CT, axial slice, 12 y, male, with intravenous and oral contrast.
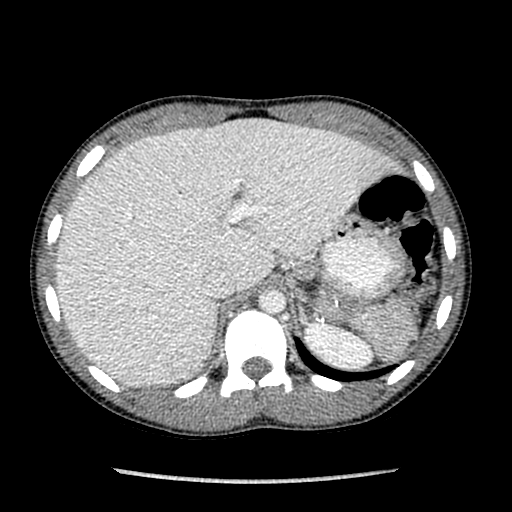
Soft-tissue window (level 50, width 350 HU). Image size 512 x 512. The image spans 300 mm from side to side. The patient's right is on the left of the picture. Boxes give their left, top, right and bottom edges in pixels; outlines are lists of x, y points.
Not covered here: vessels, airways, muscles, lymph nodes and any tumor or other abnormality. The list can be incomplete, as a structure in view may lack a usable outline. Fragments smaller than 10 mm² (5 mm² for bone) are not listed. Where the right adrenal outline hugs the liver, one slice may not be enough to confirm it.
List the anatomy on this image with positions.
- Liver: outline (248, 118) (264, 118) (345, 134) (387, 156) (411, 174) (384, 173) (364, 187) (324, 237) (307, 266) (297, 270) (275, 269) (258, 283) (222, 300) (217, 305) (209, 353) (197, 372) (165, 385) (135, 387) (125, 384) (92, 360) (75, 342) (64, 323) (56, 256) (70, 206) (91, 174) (108, 157) (136, 140)
- Spinal canal: left=242, top=357, right=269, bottom=377
- Left adrenal gland: left=298, top=303, right=308, bottom=326
- Left lung: outline (300, 345) (314, 359) (332, 370) (349, 374) (370, 373) (372, 375) (357, 379) (335, 379) (327, 375) (323, 375) (314, 370) (305, 362) (299, 351)
- Left kidney: left=304, top=322, right=372, bottom=368
- Stomach: outline (351, 213) (394, 237) (407, 263) (407, 271) (387, 295) (360, 303) (343, 320) (330, 321) (316, 307) (320, 288) (319, 254) (325, 241)
- Pancreas: outline (394, 294) (399, 294) (413, 309) (419, 320) (419, 331) (391, 359) (379, 360) (372, 344) (350, 326) (349, 320) (356, 310) (380, 304)
- Large intestine: outline (394, 174) (407, 176) (420, 187) (435, 230) (435, 289) (431, 298) (420, 303) (410, 300) (402, 292) (411, 264) (396, 236) (389, 228) (363, 217) (355, 205) (356, 199) (368, 186)
- Skeleton: left=46, top=287, right=59, bottom=319; left=48, top=215, right=61, bottom=241; outline (97, 146) (100, 146) (103, 149) (101, 157) (91, 169) (86, 173) (80, 175) (78, 173) (78, 167) (80, 163) (86, 155); outline (93, 366) (101, 370) (113, 380) (118, 388) (116, 391) (106, 387) (92, 375) (90, 372) (90, 368); outline (200, 377) (202, 377) (205, 380) (205, 382) (198, 392) (187, 397) (179, 397) (176, 394) (176, 391) (179, 388); outline (246, 311) (266, 314) (281, 326) (285, 337) (283, 367) (290, 381) (289, 390) (283, 383) (278, 385) (259, 383) (272, 370) (273, 365) (264, 357) (256, 355) (246, 359) (240, 366) (243, 373) (253, 381) (253, 387) (234, 390) (227, 396) (221, 393) (223, 382) (228, 375) (228, 360) (224, 348) (226, 333) (230, 323); left=313, top=376, right=340, bottom=391; left=388, top=361, right=413, bottom=383; outline (416, 162) (419, 163) (431, 177) (433, 181) (432, 189) (425, 188) (416, 176) (414, 170) (414, 164); left=436, top=297, right=451, bottom=326; left=444, top=229, right=455, bottom=257
- Outer skin contour: outline (187, 94) (228, 98) (326, 94) (358, 100) (384, 112) (404, 127) (442, 171) (467, 228) (471, 253) (469, 300) (461, 327) (445, 356) (418, 387) (389, 411) (356, 427) (324, 433) (266, 429) (218, 439) (179, 437) (134, 423) (103, 408) (77, 386) (50, 352) (38, 326) (30, 291) (32, 238) (46, 194) (77, 148) (108, 120) (148, 100)